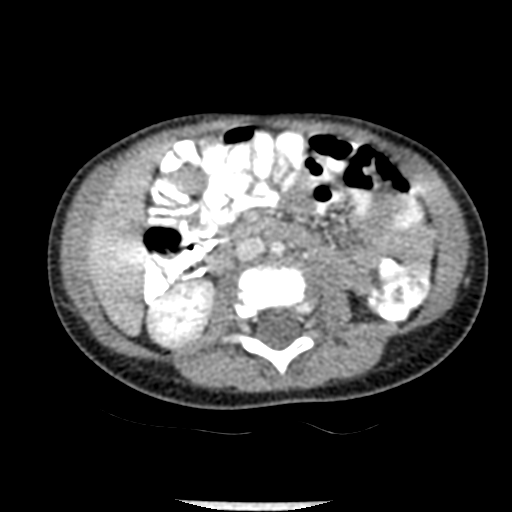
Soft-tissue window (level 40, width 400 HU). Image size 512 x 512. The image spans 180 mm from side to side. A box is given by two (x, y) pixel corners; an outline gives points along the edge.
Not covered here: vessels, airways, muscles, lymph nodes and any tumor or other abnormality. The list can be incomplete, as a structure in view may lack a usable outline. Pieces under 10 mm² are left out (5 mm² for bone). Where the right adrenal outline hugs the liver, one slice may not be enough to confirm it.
Pediatric CT, axial slice, female under 2 years old, with intravenous and oral contrast.
Anatomy:
Liver: outline (164, 141) (167, 145) (153, 168) (141, 205) (139, 240) (145, 257) (141, 316) (135, 334) (128, 335) (109, 317) (98, 297) (89, 266) (88, 236) (98, 206) (119, 170) (141, 150)
Large intestine: outline (243, 125) (253, 127) (255, 132) (242, 142) (226, 145) (223, 165) (208, 177) (202, 192) (218, 231) (219, 251) (215, 262) (199, 275) (177, 279) (155, 298) (146, 301) (147, 255) (143, 243) (143, 222) (148, 191) (160, 161) (171, 147) (181, 141); outline (385, 259) (395, 260) (408, 267) (424, 263) (428, 265) (430, 284) (428, 293) (416, 307) (399, 321) (393, 321) (381, 316) (367, 303) (368, 293) (379, 278) (377, 267)
Right kidney: outline (196, 280) (209, 280) (214, 288) (213, 304) (202, 333) (195, 340) (181, 347) (165, 348) (156, 344) (147, 329) (149, 305) (174, 285) (183, 281)
Small intestine: outline (266, 132) (336, 134) (375, 144) (392, 153) (425, 205) (434, 233) (432, 253) (416, 262) (403, 261) (385, 250) (377, 240) (339, 217) (317, 212) (296, 201) (249, 209) (232, 223) (221, 225) (206, 198) (208, 181) (225, 167) (232, 144) (243, 144)
Skeleton: outline (284, 268) (293, 268) (300, 273) (304, 284) (301, 299) (289, 305) (268, 306) (258, 309) (253, 316) (240, 317) (235, 306) (237, 304) (244, 304) (239, 296) (242, 292) (239, 287) (239, 280) (242, 274) (248, 269) (281, 270); outline (303, 336) (310, 338) (313, 344) (311, 347) (301, 351) (294, 356) (288, 362) (282, 373) (267, 358) (247, 350) (243, 346) (242, 341) (240, 339) (242, 337) (254, 338) (259, 340) (269, 348) (279, 351) (285, 349) (295, 340)
Outer skin contour: outline (272, 112) (320, 113) (366, 121) (418, 142) (450, 168) (477, 210) (487, 247) (485, 291) (470, 329) (448, 356) (420, 376) (379, 393) (345, 400) (211, 410) (170, 403) (124, 384) (81, 351) (63, 326) (52, 300) (47, 247) (52, 219) (64, 190) (80, 168) (96, 154) (152, 124) (200, 113) (249, 115)